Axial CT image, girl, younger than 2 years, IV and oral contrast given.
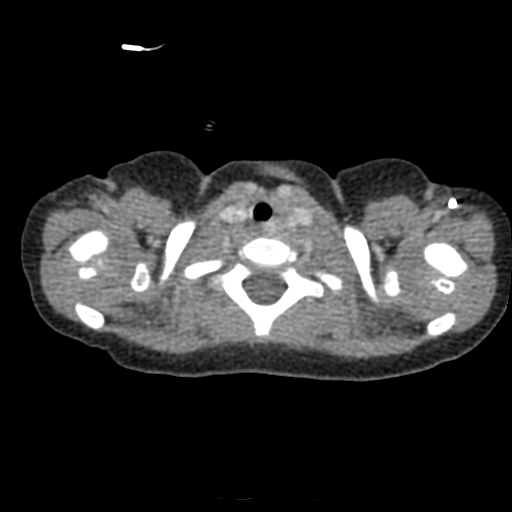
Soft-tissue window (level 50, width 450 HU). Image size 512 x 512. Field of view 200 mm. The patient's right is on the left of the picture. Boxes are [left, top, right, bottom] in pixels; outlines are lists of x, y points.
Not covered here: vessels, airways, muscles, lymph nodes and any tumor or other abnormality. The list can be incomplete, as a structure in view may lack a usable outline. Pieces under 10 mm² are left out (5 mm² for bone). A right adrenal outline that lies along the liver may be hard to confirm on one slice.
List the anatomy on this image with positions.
Spinal canal: outline 259,272 269,272 279,280 279,294 272,301 259,302 254,299 249,292 250,279 253,275. The esophagus is at [263, 218, 283, 233]. Bones at outline 92,231 100,231 107,238 107,244 105,249 99,253 93,254 83,262 78,261 73,257 69,249 78,239; [76, 304, 103, 328]; [79, 268, 95, 278]; [131, 263, 149, 291]; outline 184,222 193,222 194,227 171,271 163,280 161,277 165,267 166,245 168,238 171,231 177,225; [185, 260, 221, 279]; outline 237,264 241,264 249,271 241,281 241,287 249,299 258,305 268,306 280,299 288,288 282,273 289,268 293,268 301,277 320,284 323,292 320,296 305,295 301,297 273,320 267,334 257,335 254,322 250,316 228,295 222,286 222,282 219,280 220,276 230,271; outline 258,238 279,240 288,246 289,249 295,253 295,259 293,261 286,260 280,264 272,266 261,265 252,261 243,254 240,254 241,250 246,244; [318, 273, 341, 289]; outline 347,227 360,232 366,241 369,253 369,274 375,293 375,299 365,289 358,269 346,245 344,231; [384, 271, 399, 295]; outline 433,243 444,243 453,248 465,263 466,268 456,276 447,276 428,263 424,256 424,250 427,246; [428, 313, 454, 335]; [432, 278, 453, 293]. The skin surface is at outline 157,151 181,154 205,166 245,159 286,158 326,168 342,168 372,159 393,158 413,164 442,182 480,190 510,213 511,271 506,302 510,302 510,306 488,335 463,355 423,371 386,379 332,381 260,374 180,377 124,367 58,332 42,318 24,274 21,237 31,208 47,192 74,178.